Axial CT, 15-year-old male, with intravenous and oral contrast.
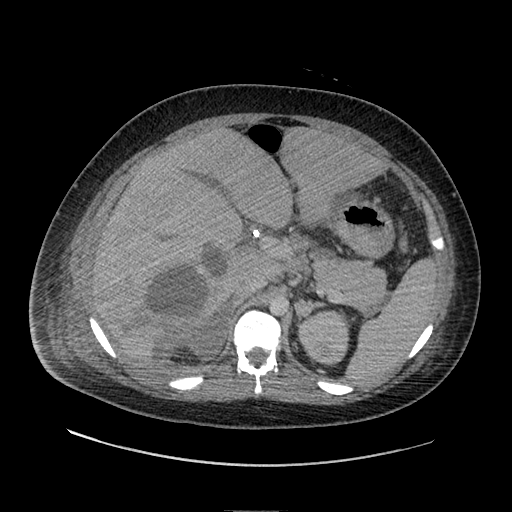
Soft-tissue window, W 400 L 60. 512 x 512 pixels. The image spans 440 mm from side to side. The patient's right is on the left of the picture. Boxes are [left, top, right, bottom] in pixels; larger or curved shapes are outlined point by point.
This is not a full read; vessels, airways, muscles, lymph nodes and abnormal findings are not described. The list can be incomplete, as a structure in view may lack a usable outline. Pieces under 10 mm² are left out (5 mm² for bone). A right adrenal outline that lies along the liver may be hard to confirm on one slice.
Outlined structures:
The liver is at outline 221,128 238,131 256,148 268,154 287,181 292,197 289,222 277,232 265,233 258,243 263,253 286,263 287,269 280,282 269,281 260,273 251,271 239,283 235,294 228,295 172,354 151,365 130,363 109,338 94,304 93,270 103,232 126,188 151,155; outline 293,126 313,128 337,136 377,157 388,167 379,175 339,195 321,224 303,226 298,217 296,181 280,159 285,133. Right adrenal gland: outline 230,299 232,299 232,302 229,312 227,332 219,353 209,360 199,360 189,347 192,338 222,305. Large intestine at [245, 123, 282, 155]; [398, 217, 408, 253]. Spinal canal: [248, 347, 265, 362]. Left adrenal gland at [295, 299, 323, 317]. Left kidney: [298, 311, 348, 365]. The pancreas is at outline 317,257 373,260 376,266 384,269 386,275 387,293 383,308 375,315 365,317 352,306 331,303 320,297 316,292 316,280 310,265 311,260. Stomach: outline 352,196 363,197 389,214 394,232 393,243 388,251 379,257 367,257 358,253 344,242 333,229 334,207 340,201. The spleen is at outline 423,258 433,260 436,277 429,313 419,335 405,354 378,377 365,381 348,379 345,372 356,349 362,325 379,316 410,266. Bones: outline 90,319 93,319 97,323 106,337 115,356 111,355 106,351 98,341 91,327; [170, 377, 202, 389]; outline 253,310 271,316 276,320 280,328 278,343 275,349 276,365 274,367 277,370 275,371 272,368 259,376 261,390 257,393 255,391 255,375 243,370 238,371 237,346 234,342 236,324 244,314 with a hole 254,346 260,346 271,351 266,363 259,369 250,365 244,355 245,351; [318, 381, 351, 394]; outline 429,325 432,327 429,337 425,343 410,357 409,354 414,344; [432, 238, 442, 248]. The skin surface is at outline 221,84 297,86 356,96 406,122 425,138 445,167 473,228 479,252 481,287 475,322 461,357 449,374 417,401 387,415 345,425 223,429 154,419 115,407 61,383 38,359 28,322 30,286 46,231 69,188 107,140 131,118 170,96.